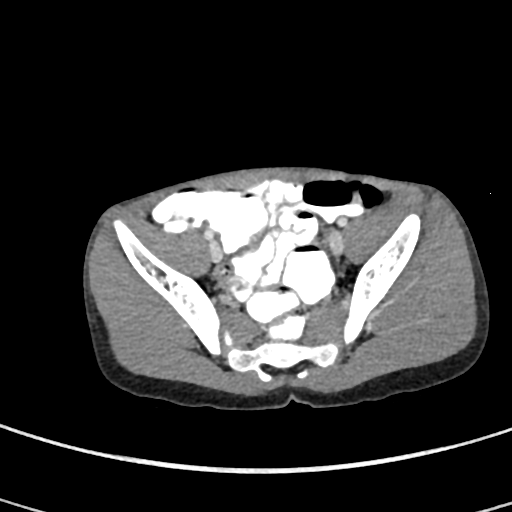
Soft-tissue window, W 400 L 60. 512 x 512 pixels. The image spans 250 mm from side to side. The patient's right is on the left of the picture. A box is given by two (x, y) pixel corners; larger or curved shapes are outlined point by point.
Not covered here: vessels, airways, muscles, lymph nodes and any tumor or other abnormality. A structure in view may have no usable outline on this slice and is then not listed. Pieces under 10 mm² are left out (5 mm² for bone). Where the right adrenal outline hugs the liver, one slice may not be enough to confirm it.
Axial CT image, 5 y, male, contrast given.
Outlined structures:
- Large intestine: outline (173, 192) (177, 193) (175, 205) (189, 225) (189, 228) (186, 231) (180, 233) (172, 233) (165, 230) (152, 218) (151, 215) (152, 209) (162, 199); outline (309, 242) (319, 243) (325, 251) (337, 282) (331, 292) (311, 306) (299, 305) (266, 323) (261, 324) (251, 319) (245, 309) (249, 297) (261, 288) (277, 284) (282, 278) (288, 253) (293, 248); outline (318, 179) (361, 180) (378, 188) (384, 199) (381, 204) (358, 216) (340, 215) (330, 224) (318, 214) (311, 218) (297, 217) (306, 208) (302, 203) (303, 184)
- Small intestine: outline (266, 178) (301, 182) (300, 202) (304, 209) (295, 217) (300, 220) (317, 218) (317, 231) (312, 240) (295, 245) (287, 252) (277, 282) (259, 287) (241, 302) (220, 288) (214, 276) (216, 266) (224, 258) (219, 235) (209, 227) (192, 227) (176, 201) (179, 190) (186, 186) (201, 191) (226, 186) (243, 188) (259, 184)
- Rectum: (262, 306)-(306, 341)
- Bones: outline (116, 220) (123, 223) (159, 260) (191, 278) (203, 291) (219, 321) (217, 335) (220, 352) (218, 354) (212, 353) (205, 346) (174, 307) (138, 273) (120, 243) (114, 226); (225, 333)-(231, 345); outline (270, 343) (285, 343) (309, 348) (333, 344) (337, 348) (337, 353) (333, 362) (326, 366) (318, 364) (312, 358) (301, 359) (286, 367) (278, 367) (262, 362) (258, 367) (270, 377) (268, 381) (262, 380) (254, 369) (240, 371) (230, 365) (228, 353) (232, 349) (252, 351) (264, 344); (298, 371)-(307, 377); outline (410, 214) (415, 214) (419, 218) (418, 237) (411, 255) (383, 297) (371, 309) (358, 334) (347, 343) (344, 339) (344, 328) (349, 317) (351, 297) (358, 274) (365, 263)
- Skin surface: outline (254, 166) (307, 166) (381, 179) (407, 180) (425, 184) (444, 194) (461, 215) (471, 235) (489, 298) (489, 327) (475, 362) (460, 375) (438, 385) (341, 407) (293, 405) (262, 411) (186, 407) (134, 395) (109, 381) (96, 362) (82, 293) (84, 254) (98, 219) (110, 207) (133, 196) (216, 172)